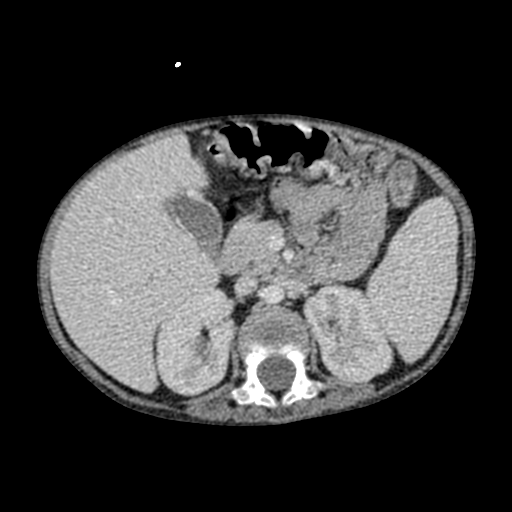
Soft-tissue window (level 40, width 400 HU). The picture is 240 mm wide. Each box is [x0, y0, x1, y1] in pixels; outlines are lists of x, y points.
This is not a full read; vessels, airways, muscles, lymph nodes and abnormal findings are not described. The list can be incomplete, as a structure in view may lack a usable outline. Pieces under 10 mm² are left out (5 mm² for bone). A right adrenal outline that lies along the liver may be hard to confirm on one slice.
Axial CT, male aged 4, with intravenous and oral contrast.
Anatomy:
Spinal canal: [258, 358, 295, 390]
Liver: outline 176,134 187,136 210,183 201,189 189,187 166,193 161,198 161,206 171,221 213,264 221,280 212,290 186,296 157,324 152,338 152,353 159,383 151,393 144,393 104,371 70,338 51,290 51,255 56,234 70,206 102,169 144,145; about 57.8 cm² on this slice
Gallbladder: outline 188,189 200,192 214,206 220,217 221,245 216,263 212,262 192,237 171,218 162,204 166,195; about 5.6 cm² on this slice
Spleen: outline 442,195 451,202 458,221 455,294 449,313 430,346 417,360 407,364 374,310 366,287 392,238 409,215 422,202; about 22.4 cm² on this slice
Pancreas: [238, 219, 284, 275]; about 4.0 cm² on this slice
Duodenum: outline 251,212 256,213 259,216 259,218 246,230 240,243 237,246 237,256 240,269 236,274 232,276 226,276 222,274 217,267 225,240 232,226 243,216; about 2.5 cm² on this slice
Small intestine: outline 276,175 296,178 304,186 325,182 340,189 347,186 358,188 375,176 383,177 384,235 378,242 377,254 359,277 311,285 276,273 300,251 288,222 288,212 278,213 268,197 270,182; about 21.0 cm² on this slice
Large intestine: outline 228,120 266,120 314,126 341,132 355,144 377,146 395,158 414,161 418,166 418,178 411,202 406,207 394,205 382,172 365,178 356,186 349,180 342,186 331,182 325,174 305,179 293,167 288,172 269,172 262,179 241,177 234,167 220,168 209,160 205,147 215,126; [224, 204, 237, 223]; about 22.0 cm² on this slice
Right kidney: outline 215,290 227,299 206,315 194,344 204,361 214,341 210,329 224,320 231,320 233,333 225,372 220,380 196,395 177,393 162,381 156,368 155,341 158,327 188,297; about 12.1 cm² on this slice
Left kidney: outline 331,284 355,288 364,294 393,350 388,371 375,374 365,382 349,382 338,378 324,364 304,305 309,297; about 13.3 cm² on this slice
Skeleton: outline 255,346 264,348 266,351 265,356 258,363 255,369 256,376 264,389 263,392 273,400 273,405 266,405 262,403 257,404 253,401 239,403 231,395 232,390 242,387 248,379 248,365 246,362 246,358 253,351 252,349; outline 286,346 291,346 293,350 297,350 303,356 302,363 305,377 310,382 316,384 320,388 315,398 307,399 302,397 288,405 283,402 283,398 291,390 292,384 296,376 295,364 284,352 282,352 282,349
Outer skin contour: outline 248,116 307,118 357,126 402,142 440,166 464,196 474,226 475,266 463,320 444,355 426,374 401,391 357,409 290,423 253,426 190,423 136,411 113,400 86,379 50,335 41,312 36,279 42,235 55,207 72,184 99,159 125,142 185,120